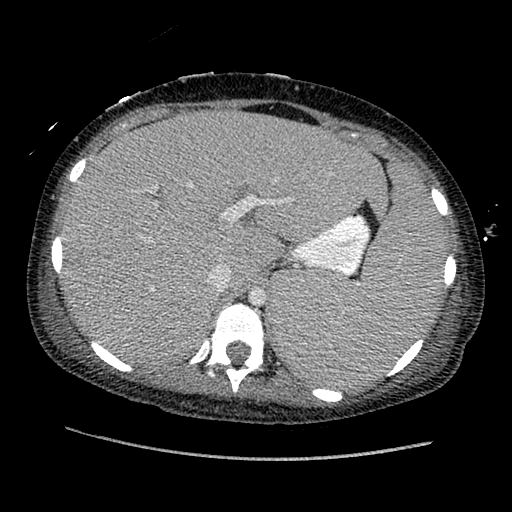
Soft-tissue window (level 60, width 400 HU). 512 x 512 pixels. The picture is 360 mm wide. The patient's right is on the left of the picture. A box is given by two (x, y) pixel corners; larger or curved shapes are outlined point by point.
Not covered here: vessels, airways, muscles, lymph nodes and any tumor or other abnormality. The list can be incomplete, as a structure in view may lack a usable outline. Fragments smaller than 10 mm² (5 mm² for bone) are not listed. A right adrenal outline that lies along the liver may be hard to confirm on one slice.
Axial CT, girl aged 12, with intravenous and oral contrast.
Structures:
Liver: outline (205, 110) (248, 112) (312, 124) (370, 152) (385, 173) (387, 211) (380, 223) (364, 203) (293, 244) (222, 305) (211, 332) (188, 360) (171, 365) (127, 361) (101, 346) (87, 333) (70, 303) (61, 257) (61, 231) (66, 207) (81, 175) (111, 141) (141, 126). Vertebral canal at (226, 341)-(251, 363). Spleen at outline (393, 158) (405, 160) (419, 172) (443, 224) (446, 242) (444, 276) (437, 306) (420, 336) (377, 379) (345, 387) (309, 381) (288, 368) (272, 347) (266, 325) (270, 280) (276, 272) (289, 266) (306, 266) (339, 276) (354, 275) (362, 267) (367, 250) (390, 209) (388, 164). Stomach: outline (354, 212) (364, 218) (370, 232) (369, 240) (355, 272) (343, 275) (327, 269) (290, 262) (289, 253) (297, 244) (316, 236). Bone: (51, 237)-(61, 272); outline (81, 160) (85, 161) (85, 166) (76, 180) (72, 181) (70, 179) (71, 171) (74, 166); outline (92, 342) (98, 344) (120, 361) (128, 365) (131, 369) (128, 371) (123, 371) (104, 361) (95, 352) (91, 345); outline (206, 340) (209, 342) (209, 349) (206, 355) (203, 359) (195, 363) (191, 363) (190, 361); outline (236, 304) (246, 306) (257, 315) (263, 333) (261, 339) (263, 346) (262, 362) (243, 377) (238, 384) (237, 390) (234, 391) (226, 371) (229, 368) (237, 371) (246, 369) (248, 367) (245, 361) (251, 353) (251, 347) (240, 339) (231, 341) (226, 346) (226, 355) (229, 359) (227, 364) (219, 362) (209, 364) (208, 362) (212, 355) (211, 339) (216, 330) (216, 321) (225, 307); (313, 388)-(341, 402); outline (419, 340) (422, 341) (421, 347) (414, 357) (400, 370) (391, 375) (388, 375) (402, 356); outline (433, 189) (437, 190) (446, 201) (447, 212) (445, 214) (440, 213) (434, 202) (431, 194); (444, 256)-(455, 284). Body surface (skin) at outline (218, 72) (280, 74) (361, 98) (413, 129) (449, 171) (481, 233) (485, 292) (481, 317) (461, 361) (439, 389) (399, 405) (322, 423) (260, 425) (211, 421) (174, 415) (104, 391) (63, 369) (43, 349) (30, 320) (26, 274) (38, 205) (54, 164) (86, 125) (119, 100) (183, 76).